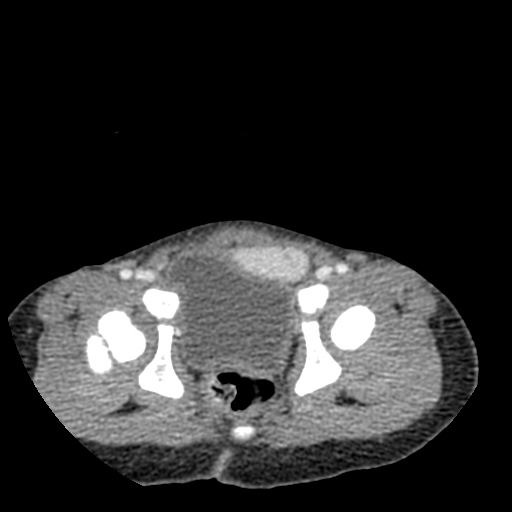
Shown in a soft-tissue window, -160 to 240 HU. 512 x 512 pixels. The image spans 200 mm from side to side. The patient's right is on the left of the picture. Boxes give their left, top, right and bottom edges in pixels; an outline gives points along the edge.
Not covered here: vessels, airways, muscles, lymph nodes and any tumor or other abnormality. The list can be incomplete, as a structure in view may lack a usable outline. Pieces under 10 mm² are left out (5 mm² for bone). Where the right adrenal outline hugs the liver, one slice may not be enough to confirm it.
Transverse CT slice, male under 2 years old, with intravenous and oral contrast.
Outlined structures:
The right femoral head is at left=87, top=312, right=144, bottom=372. The urinary bladder is at outline (187, 251) (211, 254) (253, 280) (281, 280) (291, 287) (289, 336) (283, 364) (278, 371) (261, 372) (236, 363) (200, 369) (184, 360) (180, 342) (183, 294) (172, 281) (170, 268). The rectum is at outline (229, 367) (275, 378) (284, 394) (281, 404) (246, 420) (230, 419) (213, 413) (204, 399) (200, 379) (206, 373) (217, 372). Small intestine at left=222, top=246, right=309, bottom=284. Left femoral head: left=331, top=304, right=376, bottom=348. Other bones at outline (160, 324) (171, 326) (173, 328) (170, 344) (170, 359) (173, 370) (183, 387) (182, 394) (177, 398) (164, 396) (154, 391) (144, 389) (139, 383) (139, 375) (156, 354) (159, 339) (158, 326); left=142, top=288, right=178, bottom=318; left=235, top=427, right=252, bottom=436; outline (310, 321) (315, 321) (317, 323) (319, 338) (322, 345) (339, 365) (341, 370) (337, 378) (331, 383) (311, 392) (299, 395) (295, 391) (295, 387) (306, 362) (306, 341) (302, 331) (302, 322); left=298, top=284, right=328, bottom=313. The skin surface is at outline (231, 219) (267, 222) (334, 244) (381, 254) (408, 266) (436, 286) (465, 321) (478, 361) (471, 392) (443, 429) (421, 448) (393, 463) (317, 481) (264, 489) (210, 481) (144, 483) (121, 473) (86, 447) (50, 408) (24, 363) (12, 326) (17, 306) (34, 289) (58, 276) (107, 260) (173, 232).